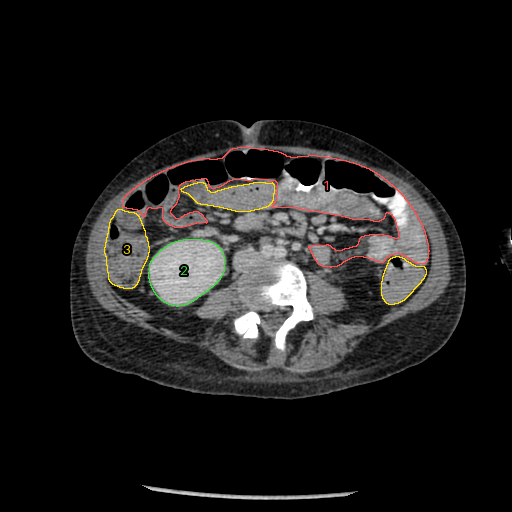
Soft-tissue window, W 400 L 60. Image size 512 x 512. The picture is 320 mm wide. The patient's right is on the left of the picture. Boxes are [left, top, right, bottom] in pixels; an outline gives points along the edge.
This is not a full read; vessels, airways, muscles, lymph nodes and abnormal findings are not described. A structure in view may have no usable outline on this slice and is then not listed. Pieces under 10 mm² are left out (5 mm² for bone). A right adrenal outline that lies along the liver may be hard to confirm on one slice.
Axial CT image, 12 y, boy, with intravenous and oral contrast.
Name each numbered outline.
1: small intestine
2: right kidney
3: large intestine
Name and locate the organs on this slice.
Small intestine: outline 237,147 268,149 291,157 326,156 353,162 376,172 404,196 419,218 428,243 427,261 416,263 395,253 383,262 355,256 337,266 318,264 308,246 328,244 341,250 355,246 364,235 383,234 397,238 394,218 387,212 383,219 373,221 296,207 272,207 277,193 274,180 233,179 215,188 211,188 205,178 182,183 178,188 177,202 170,212 179,218 198,211 206,223 174,227 163,220 161,207 149,207 142,216 138,210 122,206 125,195 151,176 187,161 221,158. The large intestine is at outline 117,209 134,212 139,216 149,246 148,256 141,270 139,280 132,288 119,287 112,284 108,279 104,247 110,219; [180, 182, 274, 211]; [381, 256, 426, 304]. Right kidney: outline 183,239 202,239 216,244 223,252 224,271 220,279 203,294 187,304 176,306 164,302 155,294 149,282 148,272 150,261 161,249. Bones at [234, 311, 260, 338]; outline 287,264 297,268 305,280 305,295 311,307 312,318 309,320 300,320 290,328 285,334 283,348 281,349 276,346 276,333 292,314 294,310 293,306 281,306 272,303 271,298 266,297 266,294 263,292 266,287 272,286 279,281 280,276 278,271 281,267. The skin surface is at outline 273,119 314,122 351,134 403,166 439,201 457,231 465,262 463,308 449,338 423,361 388,377 296,399 185,391 115,371 91,359 80,347 72,327 70,264 78,231 98,196 137,155 177,131 216,120 251,124; [499, 233, 510, 268].